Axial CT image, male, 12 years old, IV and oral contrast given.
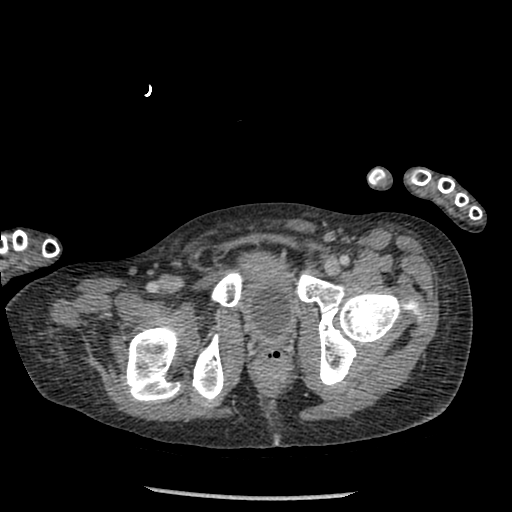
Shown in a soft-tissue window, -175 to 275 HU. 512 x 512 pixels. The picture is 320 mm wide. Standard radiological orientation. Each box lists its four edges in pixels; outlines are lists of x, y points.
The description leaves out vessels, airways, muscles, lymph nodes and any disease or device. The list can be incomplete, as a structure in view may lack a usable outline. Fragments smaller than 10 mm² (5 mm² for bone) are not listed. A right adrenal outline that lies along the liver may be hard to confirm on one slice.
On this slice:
- Bladder: outline (248, 251) (271, 252) (279, 257) (291, 272) (293, 319) (289, 333) (281, 343) (269, 343) (258, 338) (251, 331) (242, 314) (241, 303) (248, 273) (240, 262) (240, 256)
- Rectum: left=253, top=347, right=291, bottom=393
- Upper right femur: outline (156, 327) (165, 329) (173, 327) (177, 333) (178, 339) (164, 377) (169, 382) (178, 381) (180, 385) (173, 394) (166, 397) (137, 399) (131, 393) (127, 378) (130, 343) (141, 332)
- Upper left femur: outline (363, 294) (390, 295) (397, 299) (413, 296) (419, 301) (424, 310) (423, 318) (420, 321) (412, 310) (401, 309) (387, 330) (380, 336) (371, 340) (353, 339) (342, 329) (340, 313) (352, 298)
- Remaining bones: left=1, top=236, right=7, bottom=253; left=12, top=230, right=27, bottom=250; left=42, top=239, right=58, bottom=257; left=192, top=334, right=223, bottom=399; left=212, top=273, right=241, bottom=306; outline (303, 274) (343, 288) (344, 294) (337, 305) (338, 309) (332, 318) (332, 325) (354, 347) (356, 353) (347, 373) (340, 381) (333, 384) (325, 384) (320, 378) (321, 346) (318, 328) (323, 313) (316, 301) (306, 302) (299, 297) (297, 293) (298, 282); left=371, top=171, right=384, bottom=182; left=412, top=170, right=430, bottom=185; left=438, top=178, right=454, bottom=193; left=455, top=193, right=468, bottom=206; left=469, top=206, right=481, bottom=219
- Body surface (skin): outline (261, 202) (299, 203) (348, 214) (409, 214) (430, 222) (449, 238) (467, 275) (473, 324) (463, 377) (455, 395) (439, 414) (398, 433) (342, 445) (214, 450) (162, 443) (110, 427) (55, 403) (39, 390) (22, 359) (8, 318) (8, 306) (19, 284) (1, 279) (1, 232) (20, 227) (45, 232) (58, 242) (61, 259) (67, 263) (117, 260) (151, 247) (198, 216); left=370, top=169, right=391, bottom=188; outline (414, 168) (433, 170) (450, 177) (458, 183) (482, 208) (485, 216) (483, 225) (476, 230) (463, 229) (452, 222) (435, 205) (413, 194) (404, 184) (403, 178) (406, 173)